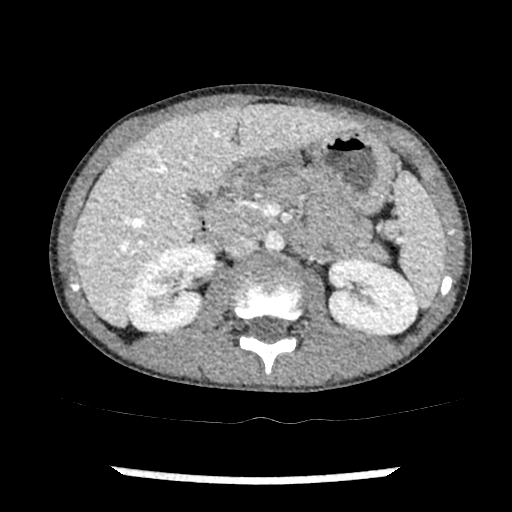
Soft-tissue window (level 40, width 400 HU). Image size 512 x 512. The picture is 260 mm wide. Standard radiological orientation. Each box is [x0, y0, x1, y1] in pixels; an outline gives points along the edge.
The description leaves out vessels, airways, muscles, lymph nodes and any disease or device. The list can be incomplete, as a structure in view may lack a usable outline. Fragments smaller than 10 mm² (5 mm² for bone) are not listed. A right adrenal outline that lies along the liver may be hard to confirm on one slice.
Transverse CT slice, 9-year-old boy, contrast-enhanced.
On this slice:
Spinal canal: outline 262,314 270,314 276,316 284,322 286,327 285,332 278,340 272,342 261,341 255,338 250,333 250,321 256,316
Liver: outline 255,104 308,108 355,122 361,127 332,131 285,152 240,157 225,168 210,189 188,189 189,204 197,214 192,236 183,243 156,252 139,268 129,287 127,323 123,327 103,319 86,298 72,251 74,230 100,176 125,150 167,120; about 58.9 cm² on this slice
Gallbladder: [189, 190, 209, 209]
Spleen: outline 403,171 411,173 428,194 438,214 444,237 445,253 441,279 430,305 425,309 420,307 417,294 402,270 400,261 403,234 394,192 398,176; about 12.0 cm² on this slice
Stomach: outline 289,153 296,153 301,157 302,161 299,166 287,171 283,171 262,178 253,177 250,174 250,166; outline 347,129 364,130 374,135 385,144 391,156 393,175 390,190 382,206 372,213 358,211 334,182 316,166 311,157 311,147 315,141; about 14.7 cm² on this slice
Pancreas: outline 229,201 249,202 255,204 262,215 275,221 275,225 256,237 239,236 231,239 225,238 216,225 214,211 219,204; outline 373,243 377,243 385,248 389,256 386,261 380,262 376,260 348,256; about 5.7 cm² on this slice
Duodenum: outline 230,175 237,176 241,181 241,185 235,193 221,200 213,210 212,215 215,228 223,238 225,243 220,251 216,251 210,246 200,242 196,238 195,229 200,216 210,207 212,193 216,185 221,179; outline 292,221 301,222 307,228 305,248 301,254 297,253 294,250 279,230 279,228 282,225; about 5.2 cm² on this slice
Small intestine: outline 306,167 312,167 325,176 351,207 370,223 371,237 361,248 335,259 324,259 310,254 307,251 309,227 304,196 301,194 282,203 267,194 266,186 272,179; about 12.9 cm² on this slice
Right kidney: outline 185,244 203,244 214,255 212,270 204,276 195,277 185,287 187,291 201,296 199,313 186,325 167,331 145,332 136,328 127,309 135,278 154,256; about 14.1 cm² on this slice
Left kidney: outline 352,259 382,264 408,282 415,294 418,312 405,330 394,335 363,333 340,324 332,317 328,301 336,287 328,278 330,268 336,262; about 14.2 cm² on this slice
Skeleton: [72, 284, 78, 290]; outline 255,286 260,286 261,293 265,293 268,296 274,293 280,286 289,293 295,290 299,296 295,306 292,309 294,311 299,311 299,315 294,319 286,319 271,314 257,315 250,318 240,317 236,313 235,309 240,300 246,300 248,298 246,293 250,288; outline 241,337 253,337 266,344 272,344 282,339 290,340 293,338 296,344 290,352 279,353 274,358 271,370 269,373 267,373 262,358 254,351 244,349 240,346 239,340; [441, 276, 451, 294]
Outer skin contour: outline 227,84 296,86 365,102 412,127 447,168 461,194 469,220 469,281 461,306 450,323 406,364 368,381 321,391 267,392 204,387 157,378 118,363 90,343 66,317 52,283 50,234 60,196 78,163 96,140 127,114 183,92